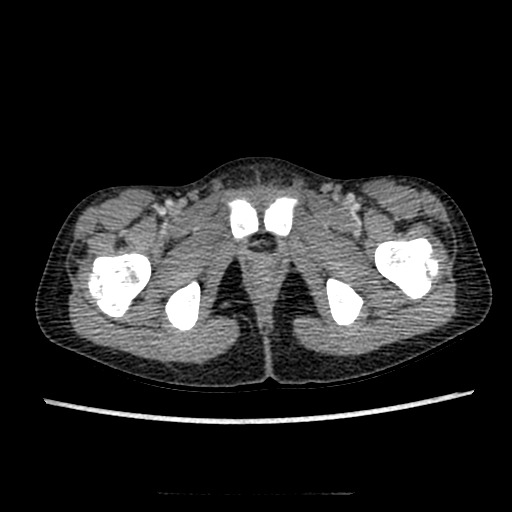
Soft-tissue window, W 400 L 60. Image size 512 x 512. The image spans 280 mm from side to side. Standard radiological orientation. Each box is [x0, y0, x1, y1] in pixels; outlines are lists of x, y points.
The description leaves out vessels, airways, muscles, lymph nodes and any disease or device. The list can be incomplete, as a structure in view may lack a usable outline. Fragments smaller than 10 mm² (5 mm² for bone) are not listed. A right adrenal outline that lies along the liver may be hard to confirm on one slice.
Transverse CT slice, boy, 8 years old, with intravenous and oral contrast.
On this slice:
Right proximal femur: outline 127,254 145,257 149,262 150,274 146,284 128,301 125,311 120,315 114,316 98,306 90,289 94,261 104,256 116,258
Left proximal femur: outline 417,238 425,238 429,243 431,257 437,261 437,273 427,276 431,282 428,291 419,298 412,299 397,284 381,273 375,262 375,253 378,247 386,241 410,241
Other bones: [165, 282, 200, 330]; [230, 200, 258, 237]; [264, 197, 295, 235]; [326, 279, 363, 325]
Skin surface: outline 254,156 279,158 336,178 413,176 441,188 464,215 487,272 491,301 483,320 442,345 384,371 346,381 303,385 267,382 208,388 161,383 107,367 68,351 47,338 36,318 36,292 58,231 80,201 111,186 184,184 226,162